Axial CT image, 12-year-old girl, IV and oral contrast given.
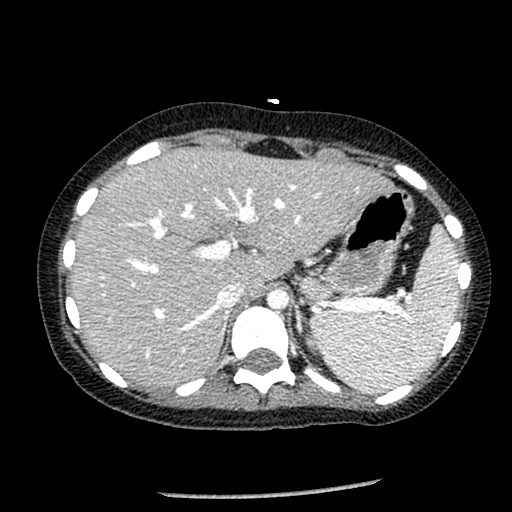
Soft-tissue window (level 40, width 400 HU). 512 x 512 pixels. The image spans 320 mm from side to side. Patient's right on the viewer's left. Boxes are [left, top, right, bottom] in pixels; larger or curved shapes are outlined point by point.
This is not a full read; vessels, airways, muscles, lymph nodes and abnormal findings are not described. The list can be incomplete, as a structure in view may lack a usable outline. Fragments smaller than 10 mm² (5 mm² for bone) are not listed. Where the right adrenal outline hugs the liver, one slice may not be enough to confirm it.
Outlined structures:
| Label | Position |
|---|---|
| Vertebral canal | [242, 347, 282, 375] |
| Liver | outline 192,146 226,147 283,160 351,162 388,177 394,186 371,199 318,251 278,276 260,283 236,282 220,290 215,301 226,312 226,318 212,367 177,387 153,391 117,373 91,347 72,287 76,241 86,214 109,182 136,164 |
| Spleen | outline 436,223 447,233 458,260 458,304 441,349 431,367 410,382 379,395 357,391 337,377 325,363 309,317 319,312 389,315 402,312 410,301 416,271 |
| Stomach | outline 395,188 402,188 411,195 414,214 387,285 376,293 367,294 342,293 333,289 323,281 322,272 337,253 353,220 368,203 |
| Pancreas | [298, 276, 334, 300] |
| Left adrenal | outline 294,300 296,301 300,312 307,320 307,324 304,322 303,323 302,334 298,331 296,326 293,308 |
| Left kidney | [304, 331, 316, 355] |
| Bone | [63, 240, 75, 267]; [66, 297, 79, 327]; outline 91,188 95,188 97,190 97,194 87,211 80,215 76,211 77,204 83,194; outline 101,363 105,364 118,374 126,383 126,385 122,387 108,379 100,368 99,365; outline 152,142 157,143 158,149 160,151 159,154 134,164 129,164 127,162 131,155 140,148; outline 200,378 203,378 204,381 195,391 185,396 177,393 176,390 180,386; outline 253,307 281,319 288,339 287,363 295,377 292,384 283,380 276,381 265,392 261,392 250,383 236,383 234,381 234,376 240,368 264,375 277,369 283,363 283,360 273,350 266,347 254,348 241,358 236,357 232,348 234,323 242,312; outline 307,369 311,369 312,371 334,383 339,387 339,391 332,392 319,386 305,372; outline 405,385 411,386 411,388 404,396 399,399 386,404 381,404 376,401 379,397 385,395 388,392; outline 397,165 405,166 419,175 425,182 426,187 424,189 421,189 411,184 398,173 395,167; outline 455,322 459,322 460,324 459,334 452,347 444,355 442,355 441,352 443,349 444,342 450,327; [445, 215, 462, 237]; [459, 263, 470, 288] |
| Body surface (skin) | outline 194,102 335,112 369,120 411,143 465,198 479,222 489,253 489,305 477,342 463,368 430,405 406,419 385,425 336,423 264,431 186,429 138,419 104,405 89,395 59,363 44,327 36,281 40,238 54,202 80,168 124,130 160,110 |